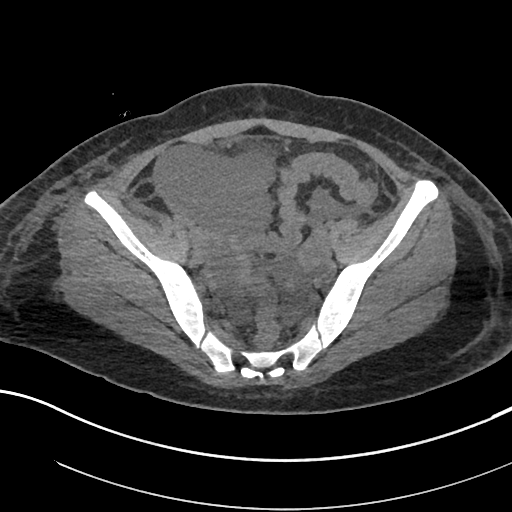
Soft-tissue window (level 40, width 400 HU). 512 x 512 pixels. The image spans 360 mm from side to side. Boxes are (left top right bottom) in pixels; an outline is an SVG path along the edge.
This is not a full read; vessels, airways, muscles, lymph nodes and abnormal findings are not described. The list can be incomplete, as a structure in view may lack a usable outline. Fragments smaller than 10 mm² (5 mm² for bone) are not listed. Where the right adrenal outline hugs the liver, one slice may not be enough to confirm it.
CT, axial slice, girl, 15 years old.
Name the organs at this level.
Small bowel, large bowel and rectum.
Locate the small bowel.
Outline M177 217L184 218L215 236L216 244L215 251L212 257L206 263L199 267H189L192 247L186 233L176 220Z; area 5.4 cm².
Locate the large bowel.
Outline M314 151L332 153L348 161L356 168L361 181L373 179L378 186L375 200L368 206L348 201L330 179L319 174L313 175L311 181L300 183L295 193L298 205L306 214L299 229L302 236L300 244L288 254L251 250L246 255L252 265L247 282L244 286L238 284L236 279L240 264L230 245L232 236L235 233L254 234L265 230H273L278 236L281 235L277 197V186L281 182L280 169L293 158Z; area 28.0 cm².
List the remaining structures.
- Rectum: outline M251 271L257 272L266 277L276 293L275 316L279 324L280 331L275 346L269 350L257 349L254 341L257 333L255 314L259 307V302L248 288Z; area 8.2 cm²
- Bone: outline M90 192H95L120 216L150 253L160 259L176 263L186 273L201 304L204 331L199 346L178 323L156 274L120 241L101 214L85 201Z; outline M209 333L213 335L230 351V360L233 369L223 372L218 371L216 369L210 356L202 348V343Z; (241 368 262 377); outline M422 180L429 181L436 187L437 196L419 211L399 243L368 276L345 327L303 369L294 367L295 354L291 350L281 354L271 365L262 367L253 364L244 352L258 354L286 350L299 342L313 326L319 342H322L318 318L338 276L349 265L368 260L379 249L409 201L416 183Z; (269 368 283 376)
- Body surface (skin): outline M248 82L292 86L315 94L349 98L378 108L426 136L483 183L511 215L510 354L462 379L405 399L335 413L266 415L212 411L165 401L125 389L39 351L1 342V200L75 146L123 120L161 112L205 90Z